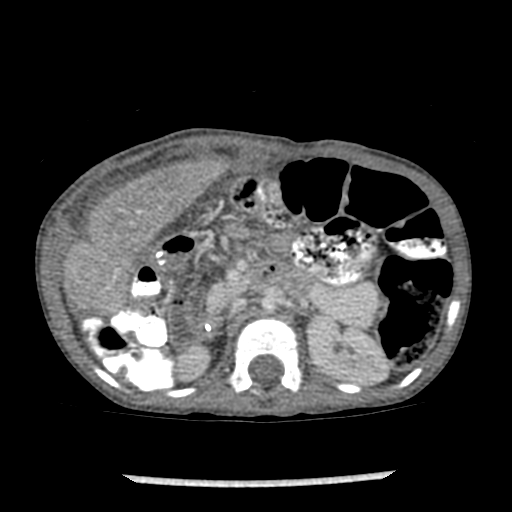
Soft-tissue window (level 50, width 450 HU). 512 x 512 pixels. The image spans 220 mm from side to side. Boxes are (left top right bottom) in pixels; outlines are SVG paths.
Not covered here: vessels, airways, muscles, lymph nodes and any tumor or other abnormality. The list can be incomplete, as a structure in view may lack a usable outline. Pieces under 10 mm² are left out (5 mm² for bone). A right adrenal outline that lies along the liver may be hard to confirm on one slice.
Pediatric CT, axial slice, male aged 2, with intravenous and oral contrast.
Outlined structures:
Spinal canal at (250 357 281 384). Liver: outline M206 158L223 159L229 166L141 249L131 269L122 305L109 312L76 308L63 290L64 257L72 243L88 237L89 217L95 207L113 192L148 172L187 160Z. Pancreas at (206 280 246 314). The duodenum is at (198 316 219 338); (247 260 282 289). The small intestine is at outline M236 222L290 233L285 254L289 263L308 279L330 290H345L370 282L379 300L377 314L370 326L363 329L338 321L303 297L283 289L279 283L285 274L284 264L268 251L248 248L230 256L224 265L225 277L207 286L203 301L205 312L195 321V330L202 340L191 342L175 352L168 334V316L160 303L165 292L162 272L154 262L140 256L157 236L177 226L203 228Z. Large intestine at outline M145 262L153 264L161 277L162 294L157 304L166 317L175 374L174 387L151 392L134 390L106 371L87 350L77 329L78 319L84 314L118 312L126 303L134 270Z; outline M315 155L344 156L409 176L424 190L444 223L453 266V285L445 318L430 350L401 376L394 375L384 348L372 330L382 305L374 283V271L363 281L342 288L325 285L305 274L288 256L293 235L305 223L286 230L274 228L258 217L235 210L226 198L229 183L238 176L268 175L296 157Z. The right kidney is at (176 345 210 382). The left kidney is at outline M317 315L328 316L346 328L360 330L377 342L389 364L388 377L376 385L368 386L345 383L321 374L312 364L306 345V327Z. Bones at (95 369 118 387); (168 388 193 397); outline M261 319H274L283 322L294 334L297 367L300 372V381L295 391L282 384L284 364L272 353L258 354L250 360L247 373L252 383L248 388L236 391L231 382L230 379L236 367L238 339L246 326Z; (338 384 359 393); (400 368 420 386); (448 301 459 324). Skin surface at outline M190 128L257 132L306 143L355 144L412 164L445 191L459 215L467 238L469 305L463 330L451 356L418 393L383 407L327 415L247 419L156 415L114 403L74 368L48 326L36 285L34 254L44 217L56 199L94 165L137 144Z.